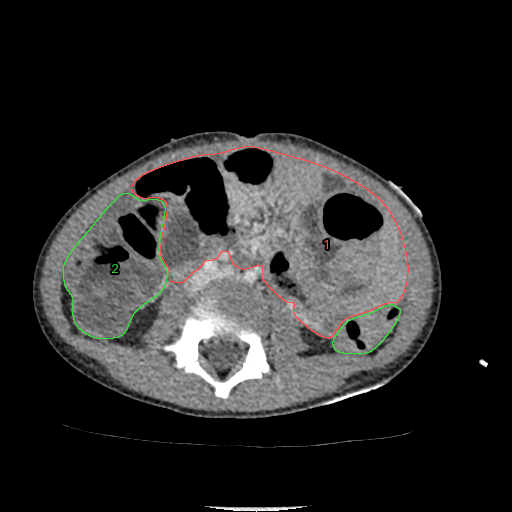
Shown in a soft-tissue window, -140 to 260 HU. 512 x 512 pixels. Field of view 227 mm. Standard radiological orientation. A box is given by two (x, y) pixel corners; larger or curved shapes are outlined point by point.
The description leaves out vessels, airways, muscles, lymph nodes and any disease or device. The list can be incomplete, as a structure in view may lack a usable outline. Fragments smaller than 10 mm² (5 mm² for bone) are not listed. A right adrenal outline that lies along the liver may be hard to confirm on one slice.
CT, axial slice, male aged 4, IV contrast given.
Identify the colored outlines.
1: small bowel
2: large bowel
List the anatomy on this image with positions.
| Label | Position |
|---|---|
| Large bowel | outline (122, 193) (129, 193) (140, 200) (158, 199) (163, 202) (165, 211) (158, 251) (167, 277) (162, 290) (133, 314) (122, 335) (97, 338) (83, 332) (74, 322) (73, 301) (64, 285) (63, 265) (74, 246); outline (390, 304) (400, 309) (399, 316) (391, 330) (375, 348) (369, 352) (360, 354) (343, 353) (334, 349) (332, 344) (333, 338) (344, 323) (352, 318) (367, 314) |
| Small bowel | outline (243, 146) (263, 148) (325, 166) (377, 196) (395, 220) (405, 247) (408, 273) (401, 298) (346, 318) (328, 338) (312, 331) (295, 316) (294, 304) (284, 301) (263, 280) (260, 265) (239, 268) (232, 263) (227, 251) (222, 251) (216, 259) (206, 260) (183, 282) (170, 281) (169, 270) (160, 254) (166, 203) (158, 197) (139, 197) (132, 191) (132, 184) (142, 174) (160, 166) |
| Bone | outline (201, 310) (218, 316) (224, 321) (224, 325) (228, 329) (226, 330) (221, 326) (220, 330) (213, 332) (214, 335) (205, 339) (202, 338) (198, 342) (197, 361) (214, 381) (225, 382) (242, 368) (250, 348) (250, 345) (238, 336) (242, 330) (254, 333) (259, 337) (269, 368) (261, 374) (260, 378) (250, 378) (238, 382) (229, 390) (225, 398) (217, 396) (215, 387) (200, 375) (187, 372) (183, 367) (178, 367) (176, 354) (165, 348) (180, 339) (186, 320) (189, 318) (198, 320) (200, 318) (196, 311) (200, 314) |
| Body surface (skin) | outline (206, 132) (225, 132) (243, 137) (287, 133) (309, 138) (386, 178) (413, 202) (423, 218) (437, 255) (440, 302) (428, 339) (395, 377) (370, 391) (304, 411) (249, 419) (201, 417) (118, 393) (77, 370) (52, 346) (36, 314) (33, 284) (39, 255) (56, 224) (88, 190) (115, 172) (169, 142) |